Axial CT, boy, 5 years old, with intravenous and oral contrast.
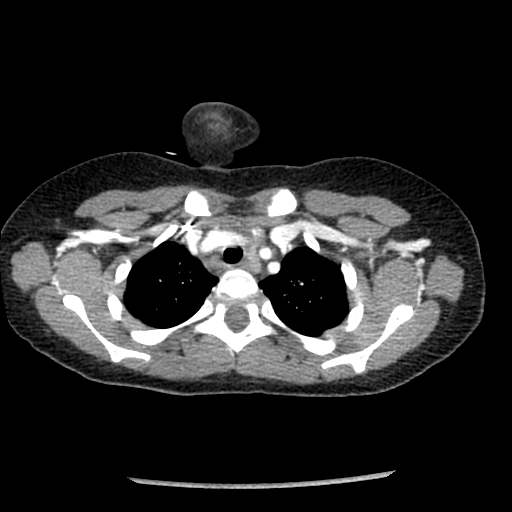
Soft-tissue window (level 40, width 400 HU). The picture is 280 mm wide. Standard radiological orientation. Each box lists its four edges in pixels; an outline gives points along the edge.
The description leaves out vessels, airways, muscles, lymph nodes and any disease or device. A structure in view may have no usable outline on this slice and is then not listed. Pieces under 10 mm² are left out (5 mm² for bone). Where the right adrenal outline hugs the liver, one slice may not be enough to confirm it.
Structures:
Spinal canal at left=225, top=305, right=249, bottom=330. Right lung at outline (165, 242) (173, 242) (184, 248) (216, 281) (192, 315) (170, 327) (157, 327) (134, 315) (127, 307) (124, 295) (128, 287) (128, 276) (134, 265). Left lung at outline (298, 248) (308, 248) (330, 262) (339, 271) (345, 286) (347, 308) (341, 320) (316, 335) (301, 333) (283, 321) (272, 300) (260, 286) (263, 280) (277, 274) (282, 269) (283, 260). The esophagus is at left=239, top=260, right=259, bottom=269. Bones at outline (65, 295) (77, 296) (82, 301) (89, 322) (101, 336) (118, 347) (147, 354) (149, 356) (149, 359) (145, 360) (143, 358) (124, 357) (119, 361) (114, 361) (111, 358) (106, 347) (85, 324) (83, 320) (73, 310) (67, 308) (64, 305) (63, 297); left=107, top=294, right=121, bottom=319; left=115, top=260, right=131, bottom=283; left=132, top=328, right=173, bottom=345; left=153, top=224, right=177, bottom=246; left=185, top=191, right=208, bottom=215; outline (206, 300) (208, 300) (211, 303) (213, 308) (210, 313) (195, 321) (185, 324) (185, 322) (202, 307); outline (251, 303) (254, 303) (257, 306) (257, 315) (261, 322) (265, 326) (270, 327) (272, 331) (251, 340) (238, 351) (234, 349) (230, 350) (229, 346) (217, 336) (196, 330) (195, 327) (209, 319) (215, 313) (216, 306) (218, 304) (222, 304) (225, 308) (223, 320) (227, 328) (234, 333) (241, 332) (250, 323) (247, 305); left=214, top=269, right=257, bottom=298; left=262, top=300, right=282, bottom=325; left=269, top=189, right=296, bottom=216; left=300, top=336, right=334, bottom=355; left=304, top=234, right=319, bottom=251; outline (399, 305) (411, 306) (414, 312) (413, 314) (409, 319) (401, 323) (371, 352) (365, 362) (365, 366) (362, 371) (357, 372) (354, 369) (353, 365) (349, 362) (340, 363) (326, 368) (322, 367) (322, 364) (328, 360) (362, 351) (374, 343) (382, 335) (385, 329) (385, 325) (394, 308); left=341, top=263, right=356, bottom=289; left=345, top=298, right=363, bottom=331. Skin surface: outline (207, 102) (236, 106) (255, 120) (257, 135) (242, 157) (247, 163) (298, 165) (336, 157) (370, 157) (405, 168) (449, 196) (475, 232) (485, 278) (483, 312) (465, 341) (446, 358) (402, 385) (380, 393) (343, 397) (174, 395) (110, 385) (63, 367) (27, 343) (13, 328) (1, 299) (1, 224) (36, 187) (86, 160) (118, 152) (178, 156) (183, 148) (185, 116) (195, 106).